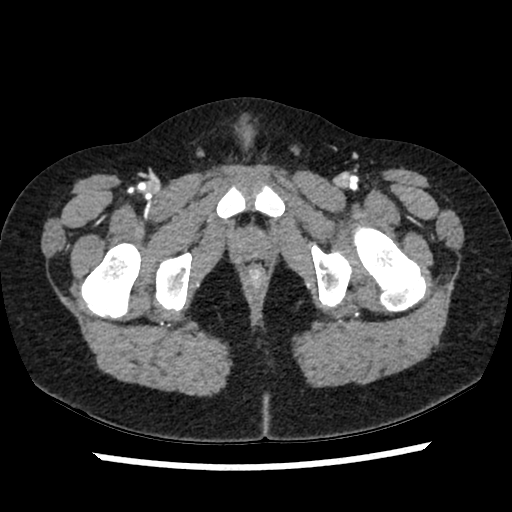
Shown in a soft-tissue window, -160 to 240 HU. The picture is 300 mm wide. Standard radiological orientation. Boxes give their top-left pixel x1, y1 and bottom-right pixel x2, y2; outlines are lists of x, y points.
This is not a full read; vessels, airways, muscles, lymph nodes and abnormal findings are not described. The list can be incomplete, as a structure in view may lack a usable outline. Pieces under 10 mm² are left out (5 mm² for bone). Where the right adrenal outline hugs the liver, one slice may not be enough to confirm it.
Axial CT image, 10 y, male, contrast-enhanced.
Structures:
Upper right femur at outline [122, 243, 129, 243, 136, 248, 140, 256, 140, 267, 131, 286, 125, 314, 118, 317, 107, 317, 93, 312, 87, 306, 82, 298, 81, 286, 87, 276, 102, 262, 107, 252]. Prostate gland at x1=234 y1=226 x2=269 y2=258. Rectum: x1=245 y1=262 x2=266 y2=301. Upper left femur: outline [357, 227, 372, 228, 382, 232, 419, 268, 425, 283, 425, 293, 407, 309, 391, 312, 382, 305, 380, 291, 383, 288, 358, 257, 354, 235]. The remaining bones are at x1=156 y1=253 x2=192 y2=310; x1=216 y1=187 x2=245 y2=218; x1=255 y1=186 x2=284 y2=216; x1=311 y1=245 x2=351 y2=306. Body surface (skin): outline [237, 97, 280, 102, 317, 114, 361, 136, 422, 146, 464, 168, 486, 190, 510, 228, 510, 298, 485, 367, 469, 389, 417, 417, 352, 437, 304, 443, 261, 441, 242, 445, 197, 445, 141, 437, 108, 427, 56, 402, 36, 384, 22, 358, 1, 298, 1, 223, 20, 193, 39, 173, 70, 154, 94, 146, 133, 140, 185, 110].